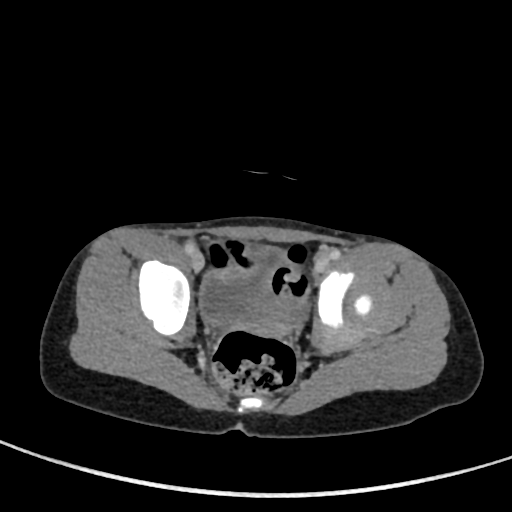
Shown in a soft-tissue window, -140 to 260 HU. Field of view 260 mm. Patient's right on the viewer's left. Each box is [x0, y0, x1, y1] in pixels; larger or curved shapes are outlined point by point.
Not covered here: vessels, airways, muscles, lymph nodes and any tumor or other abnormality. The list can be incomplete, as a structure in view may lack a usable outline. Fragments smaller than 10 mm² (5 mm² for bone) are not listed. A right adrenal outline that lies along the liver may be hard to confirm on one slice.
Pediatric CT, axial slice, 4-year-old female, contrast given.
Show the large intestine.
Outline 298,243 307,248 305,261 311,281 311,299 309,312 303,325 290,328 282,321 260,313 261,286 265,276 279,262 282,254 290,246.
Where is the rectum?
Outline 232,330 268,336 289,345 297,359 297,376 294,383 284,391 268,395 235,396 223,389 212,373 211,359 220,338.
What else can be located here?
Urinary bladder: outline 269,251 278,252 279,257 260,282 260,300 257,311 250,317 236,321 205,321 199,308 204,279 207,276 214,276 222,280 248,278 254,274 256,264 260,258
Small intestine: [207, 238, 283, 278]
Uterus and cervix: outline 263,318 273,319 284,324 285,332 283,336 278,338 261,333 256,333 245,328 231,328 236,323 255,322
Left femoral head: [354, 294, 372, 315]
Other bones: outline 153,260 176,268 185,277 188,284 189,303 186,316 182,326 172,334 159,332 141,307 140,270 145,262; [241, 398, 261, 407]; [318, 271, 353, 327]
Outer skin contour: outline 237,216 287,218 379,236 397,242 433,263 459,290 477,332 483,370 474,392 457,405 382,431 318,439 262,439 239,433 205,435 141,425 68,403 46,388 39,366 42,329 64,272 86,244 108,230 129,224 191,222